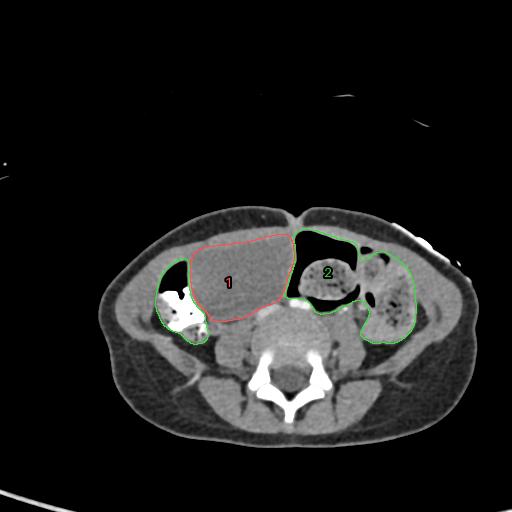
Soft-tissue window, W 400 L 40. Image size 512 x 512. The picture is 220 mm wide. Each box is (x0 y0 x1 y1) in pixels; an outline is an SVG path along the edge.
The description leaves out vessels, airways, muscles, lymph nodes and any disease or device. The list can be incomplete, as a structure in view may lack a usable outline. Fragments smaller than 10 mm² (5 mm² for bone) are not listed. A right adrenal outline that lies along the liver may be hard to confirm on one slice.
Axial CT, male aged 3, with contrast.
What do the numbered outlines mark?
1: urinary bladder
2: large intestine
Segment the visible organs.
- Small intestine: (359 245 375 257)
- Large intestine: outline M180 258H185L188 261V282L191 297L205 316L208 336L202 343H190L179 333L168 329L163 325L156 311L155 297L160 277L168 266Z; outline M301 229L317 230L352 241L363 260L384 251L402 262L411 274L415 289L416 313L411 331L394 343H372L360 335L369 314L361 300L320 314L304 299L285 297L295 261L293 236Z
- Urinary bladder: outline M276 234L290 236L294 249L293 264L281 297L246 317L227 321L210 319L192 292L190 261L193 254L202 247L245 242Z
- Bones: outline M310 351L316 353L320 357L323 371L330 381L331 387L323 391L324 394L322 397L311 399L298 407L293 414L292 420L287 422L285 420V411L280 405L270 399L259 397L257 391L252 390L248 385L258 368L263 354L269 352L271 354V361L267 366L269 383L276 388L288 402L292 401L310 385V377L313 371V366L308 361L307 357Z
- Skin surface: outline M238 206H267L289 211L331 207L370 214L412 232L460 269L474 289L478 314L475 364L469 383L456 405L436 423L415 433L386 441L339 447H251L193 439L161 429L134 411L116 386L100 326V303L106 289L129 262L170 230L200 215Z